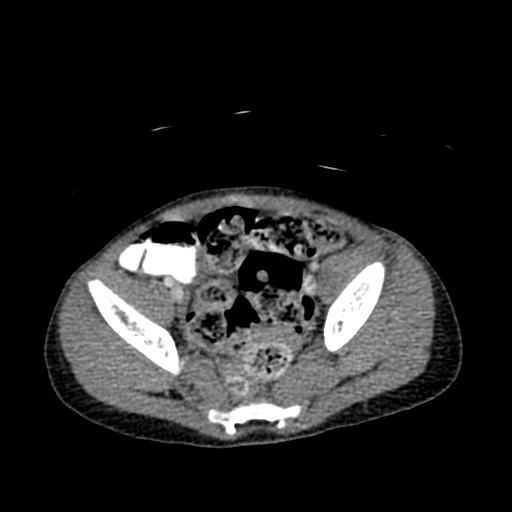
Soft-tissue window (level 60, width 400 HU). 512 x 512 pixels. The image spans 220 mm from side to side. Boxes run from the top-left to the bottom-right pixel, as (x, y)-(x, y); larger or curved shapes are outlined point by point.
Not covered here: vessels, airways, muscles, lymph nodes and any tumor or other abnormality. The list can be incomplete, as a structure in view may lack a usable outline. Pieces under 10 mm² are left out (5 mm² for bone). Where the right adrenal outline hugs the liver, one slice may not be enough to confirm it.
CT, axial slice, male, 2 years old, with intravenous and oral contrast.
Anatomy:
| Label | Position |
|---|---|
| Large intestine | outline (223, 205) (318, 214) (339, 226) (348, 238) (342, 249) (313, 259) (307, 267) (302, 288) (316, 299) (318, 306) (312, 332) (280, 376) (274, 380) (258, 378) (241, 399) (233, 398) (228, 392) (217, 362) (188, 340) (185, 318) (192, 299) (189, 286) (166, 273) (148, 276) (128, 273) (116, 263) (127, 244) (151, 225) (165, 219) (187, 220) |
| Bones | outline (93, 280) (100, 281) (128, 305) (170, 335) (178, 357) (179, 369) (176, 373) (164, 369) (152, 361) (111, 327) (100, 312) (89, 290) (88, 283); outline (261, 403) (271, 404) (283, 409) (292, 406) (299, 406) (299, 412) (295, 416) (285, 417) (283, 419) (284, 425) (282, 427) (278, 427) (280, 421) (279, 419) (269, 420) (265, 418) (251, 418) (240, 423) (236, 422) (233, 425) (234, 431) (231, 432) (229, 432) (222, 423) (219, 421) (212, 421) (208, 416) (210, 410) (214, 410) (221, 414) (227, 414) (242, 406) (249, 406) (251, 404); outline (375, 262) (379, 262) (383, 267) (383, 281) (373, 309) (358, 330) (343, 345) (332, 351) (328, 349) (324, 341) (324, 326) (330, 307) (347, 285) (362, 270) |
| Skin surface | outline (247, 186) (282, 187) (322, 198) (395, 232) (411, 243) (441, 279) (457, 317) (462, 354) (457, 374) (449, 386) (420, 405) (364, 423) (280, 443) (229, 448) (139, 439) (104, 428) (73, 411) (54, 390) (44, 355) (52, 311) (71, 275) (119, 232) (166, 204) (195, 192) |